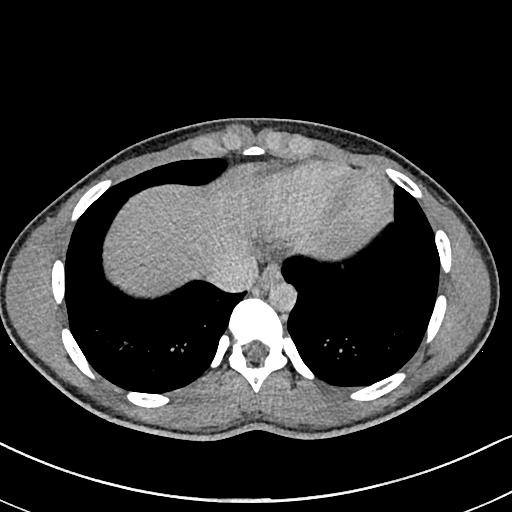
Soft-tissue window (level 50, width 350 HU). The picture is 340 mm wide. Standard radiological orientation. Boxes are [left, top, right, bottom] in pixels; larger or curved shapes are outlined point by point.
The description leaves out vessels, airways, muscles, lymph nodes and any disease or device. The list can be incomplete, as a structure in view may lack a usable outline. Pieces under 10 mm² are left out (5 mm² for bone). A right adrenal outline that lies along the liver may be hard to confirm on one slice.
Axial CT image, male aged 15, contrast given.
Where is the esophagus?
Outline 272,263 277,263 277,270 270,287 266,289 261,287 258,284 258,281 265,268.
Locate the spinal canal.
Outline 253,342 259,342 265,348 265,355 259,360 250,359 245,351 247,346.
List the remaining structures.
Right lung: outline 208,159 222,160 225,166 205,183 160,183 127,198 103,236 101,272 111,287 136,301 170,296 195,280 212,284 231,295 227,325 209,364 192,381 160,393 126,389 92,366 72,334 66,305 66,254 72,233 79,218 113,186 172,162
Left lung: outline 398,187 414,198 433,234 439,270 431,314 413,354 390,375 363,385 329,383 304,362 288,330 288,319 296,305 298,290 286,280 283,268 299,260 313,271 343,270 362,258 394,224 394,192
Heart: outline 306,161 338,163 355,170 381,174 389,181 392,194 390,219 367,245 348,257 327,259 286,253 265,239 254,223 254,188 267,176
Liver: outline 249,162 266,162 268,165 250,190 249,207 255,240 248,253 214,269 204,279 191,279 156,297 126,293 110,280 104,267 106,235 118,213 132,197 162,185 207,186 233,167
Bones: outline 57,261 59,261 63,266 63,296 59,302 56,301 53,295 51,277 53,265; outline 65,329 69,331 84,356 87,366 92,373 93,377 90,377 85,374 75,364 67,352 62,340 62,331; outline 106,180 110,182 108,187 79,216 75,219 72,219 74,208 81,197 90,188; outline 131,392 158,394 166,397 168,401 160,406 147,408 139,406 130,401 128,395; outline 223,336 227,336 229,343 223,353 220,362 215,367 213,367 211,364 216,355 220,339; outline 250,298 261,300 275,312 281,324 281,337 288,337 292,341 302,362 313,375 311,378 302,375 294,367 283,348 281,353 286,362 280,368 271,371 256,392 246,378 230,365 229,357 233,346 238,341 229,327 230,318 235,307 with a hole 253,339 261,340 270,348 263,367 247,367 241,353 240,346; [244, 146, 263, 154]; outline 398,373 402,373 404,375 403,379 393,389 379,397 372,400 357,400 351,397 353,393; outline 388,169 395,170 409,178 420,189 421,195 419,197 416,197 395,182 388,175 386,171; outline 440,296 443,296 445,298 446,308 436,334 431,340 428,341 428,325 436,301; outline 439,230 447,236 450,244 451,262 448,271 446,271 441,264 440,255 435,241 436,233
Skin surface: outline 223,118 287,118 361,134 409,160 464,210 480,231 493,257 499,300 487,338 454,377 399,415 344,435 298,439 257,430 211,441 191,441 146,433 107,421 69,398 26,359 0,320 1,260 18,235 61,194 121,150 169,130